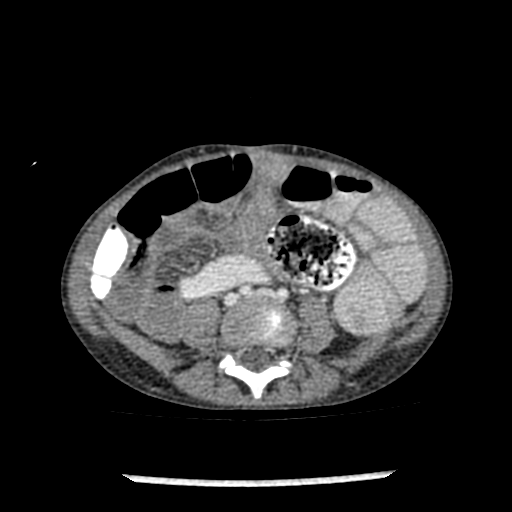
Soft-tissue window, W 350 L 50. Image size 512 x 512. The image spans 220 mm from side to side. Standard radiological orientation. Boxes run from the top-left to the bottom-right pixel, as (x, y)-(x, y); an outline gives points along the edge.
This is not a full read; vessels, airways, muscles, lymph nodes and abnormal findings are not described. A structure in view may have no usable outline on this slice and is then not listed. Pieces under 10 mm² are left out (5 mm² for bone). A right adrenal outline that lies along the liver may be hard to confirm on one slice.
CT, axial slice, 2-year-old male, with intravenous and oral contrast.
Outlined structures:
Small bowel: outline (229, 152) (285, 157) (288, 167) (277, 183) (277, 194) (288, 204) (324, 202) (338, 194) (387, 194) (411, 221) (419, 237) (429, 274) (423, 294) (382, 334) (363, 338) (349, 333) (336, 319) (332, 298) (354, 273) (360, 259) (357, 248) (345, 231) (326, 219) (304, 211) (288, 210) (276, 215) (261, 237) (261, 256) (277, 281) (274, 285) (245, 283) (193, 299) (185, 308) (181, 337) (176, 343) (148, 337) (116, 318) (102, 303) (112, 292) (113, 278) (126, 263) (130, 251) (130, 241) (121, 224) (114, 219) (117, 210) (132, 192) (160, 174); area 61.1 cm². The large bowel is at outline (111, 221) (116, 222) (125, 235) (128, 242) (128, 250) (124, 262) (112, 276) (112, 287) (110, 292) (103, 299) (99, 300) (90, 288) (89, 276) (96, 248) (106, 227); outline (287, 212) (313, 216) (349, 239) (356, 260) (351, 272) (339, 286) (327, 291) (316, 291) (283, 281) (272, 272) (264, 257) (263, 241) (271, 224); (279, 164)-(374, 203); area 18.3 cm². Bone at outline (228, 355) (231, 356) (237, 366) (241, 366) (257, 374) (272, 366) (279, 366) (280, 362) (282, 361) (289, 363) (289, 365) (286, 367) (288, 372) (284, 375) (275, 377) (267, 382) (262, 388) (259, 397) (255, 397) (251, 387) (246, 382) (234, 375) (226, 373) (225, 369) (220, 367) (220, 363); (268, 312)-(280, 328). Body surface (skin) at outline (264, 144) (305, 146) (344, 158) (394, 184) (421, 207) (441, 237) (451, 268) (451, 303) (441, 330) (421, 358) (398, 379) (374, 393) (331, 407) (267, 413) (204, 411) (161, 401) (129, 387) (111, 375) (86, 350) (64, 312) (60, 291) (62, 270) (78, 231) (105, 202) (179, 152) (204, 146) (237, 151).